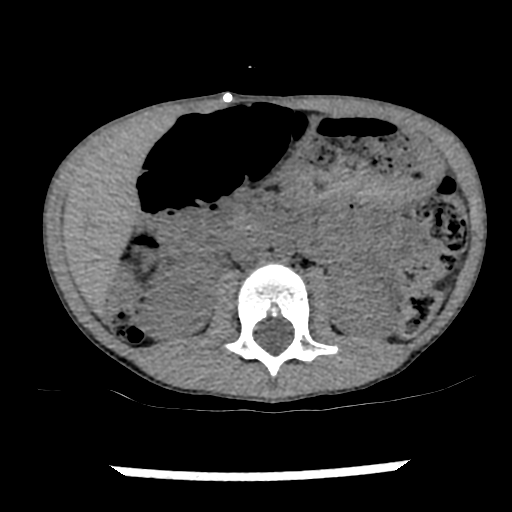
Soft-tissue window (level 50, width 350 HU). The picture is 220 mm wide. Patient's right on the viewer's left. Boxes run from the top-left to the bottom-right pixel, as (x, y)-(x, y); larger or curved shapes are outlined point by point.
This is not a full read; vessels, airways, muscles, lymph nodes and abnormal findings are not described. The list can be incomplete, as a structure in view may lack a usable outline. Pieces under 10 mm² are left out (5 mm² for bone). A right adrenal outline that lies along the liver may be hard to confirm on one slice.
Axial CT image, 6 y, male.
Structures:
| Organ or tissue | Where |
|---|---|
| Vertebral canal | (255, 318)-(294, 354) |
| Liver | outline (164, 117) (173, 117) (174, 120) (150, 144) (137, 169) (134, 179) (137, 215) (119, 254) (105, 304) (101, 314) (97, 315) (88, 307) (76, 285) (66, 255) (64, 211) (70, 186) (82, 165) (110, 139) (131, 126) |
| Stomach | outline (342, 113) (387, 118) (426, 137) (439, 150) (444, 161) (443, 172) (434, 187) (416, 202) (403, 207) (371, 203) (351, 195) (304, 205) (285, 195) (279, 175) (290, 151) (315, 119) |
| Pancreas | (228, 213)-(260, 239) |
| Duodenum | (200, 230)-(232, 249); (298, 228)-(326, 256) |
| Small bowel | outline (273, 173) (282, 195) (299, 206) (313, 207) (349, 197) (374, 206) (403, 210) (419, 230) (416, 253) (394, 262) (390, 285) (379, 269) (359, 258) (342, 256) (325, 265) (318, 263) (316, 259) (328, 241) (316, 226) (306, 227) (294, 240) (265, 240) (261, 237) (259, 219) (251, 213) (236, 210) (227, 216) (226, 230) (207, 228) (200, 233) (197, 242) (204, 255) (170, 264) (145, 285) (136, 264) (124, 254) (132, 233) (154, 227) (169, 210) (181, 212) (206, 208) (231, 197) (242, 188) (263, 182) |
| Large bowel | outline (123, 259) (130, 260) (133, 263) (144, 288) (141, 325) (145, 339) (139, 345) (130, 345) (120, 341) (101, 320) (116, 273); outline (250, 101) (272, 102) (305, 110) (309, 115) (306, 130) (278, 165) (264, 179) (244, 185) (225, 198) (200, 208) (168, 209) (153, 225) (135, 229) (141, 206) (135, 187) (138, 172) (150, 148) (178, 116) (184, 112) (209, 112); outline (447, 173) (455, 177) (457, 191) (467, 209) (469, 244) (455, 271) (433, 286) (444, 293) (437, 315) (421, 333) (402, 340) (395, 334) (395, 269) (398, 262) (418, 253) (417, 244) (422, 236) (421, 228) (408, 216) (408, 212) (427, 197) |
| Right kidney | outline (189, 260) (209, 260) (217, 265) (209, 319) (201, 329) (186, 337) (157, 339) (146, 331) (143, 324) (146, 294) (160, 274) |
| Left kidney | outline (340, 259) (368, 264) (381, 276) (389, 290) (394, 308) (395, 326) (392, 333) (384, 337) (351, 335) (333, 323) (328, 305) (327, 275) (331, 264) |
| Bone | outline (271, 264) (289, 269) (302, 281) (308, 306) (307, 329) (310, 338) (319, 344) (337, 348) (334, 353) (319, 354) (309, 361) (286, 359) (274, 375) (257, 358) (245, 358) (226, 346) (235, 342) (241, 334) (238, 305) (245, 281) (256, 270) with a hole (268, 313) (274, 317) (282, 315) (294, 329) (291, 343) (277, 356) (263, 349) (252, 335) (257, 322) |
| Body surface (skin) | outline (224, 92) (245, 97) (325, 94) (395, 104) (440, 122) (467, 149) (485, 202) (487, 231) (481, 266) (473, 288) (455, 318) (398, 373) (351, 393) (289, 403) (250, 403) (190, 395) (161, 387) (113, 359) (78, 328) (66, 311) (50, 277) (42, 239) (46, 193) (60, 163) (81, 140) (116, 118) (155, 104) (189, 101) |